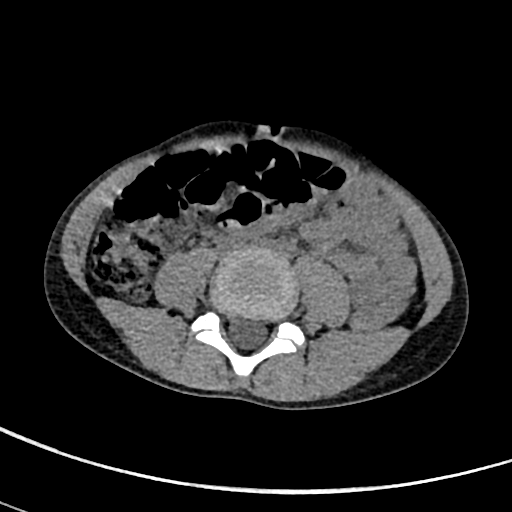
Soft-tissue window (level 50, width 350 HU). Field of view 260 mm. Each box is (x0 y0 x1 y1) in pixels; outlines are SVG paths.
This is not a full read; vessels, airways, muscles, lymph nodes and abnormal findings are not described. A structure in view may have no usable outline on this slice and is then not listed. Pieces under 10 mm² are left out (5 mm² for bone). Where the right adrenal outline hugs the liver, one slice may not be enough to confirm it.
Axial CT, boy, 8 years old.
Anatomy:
[{"structure": "large intestine", "location": ["outline M98 228L138 232L154 241L163 250L165 260L156 270L153 291L145 302L130 303L106 286L90 279L87 260Z", "(348 301 409 331)"]},
{"structure": "small intestine", "location": ["outline M261 137L337 162L375 182L388 194L399 211L416 265V288L411 298L355 308L348 283L336 268L287 241L268 237L225 239L171 254L136 229H109L98 224L123 185L156 156L174 150L226 145Z"]},
{"structure": "bones", "location": ["outline M208 313H212L218 318V332L220 336L238 356L250 357L258 354L278 336L279 327L283 323L296 326L302 333L304 339L300 344L292 343L295 347V351L270 355L259 361L248 374L241 375L235 371L232 362L223 352L196 337L204 330L199 329L194 331L192 325L199 317Z"]},
{"structure": "skin surface", "location": ["outline M222 119H245L275 126L298 124L331 132L363 151L430 209L455 245L468 293L463 335L452 355L437 371L405 389L359 403L320 409H277L234 399L190 395L162 387L99 356L62 327L46 297L44 262L52 232L69 203L98 175L124 158L191 126Z"]}]